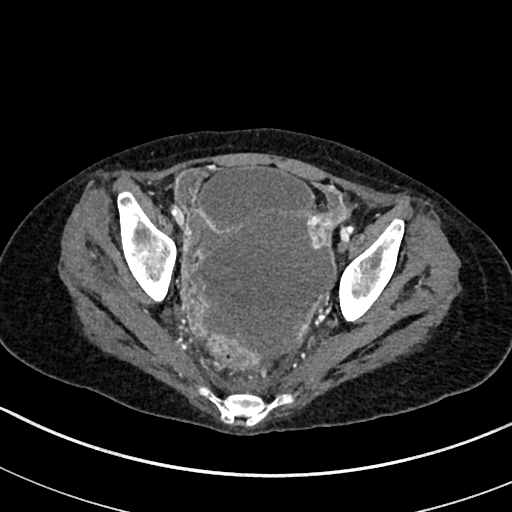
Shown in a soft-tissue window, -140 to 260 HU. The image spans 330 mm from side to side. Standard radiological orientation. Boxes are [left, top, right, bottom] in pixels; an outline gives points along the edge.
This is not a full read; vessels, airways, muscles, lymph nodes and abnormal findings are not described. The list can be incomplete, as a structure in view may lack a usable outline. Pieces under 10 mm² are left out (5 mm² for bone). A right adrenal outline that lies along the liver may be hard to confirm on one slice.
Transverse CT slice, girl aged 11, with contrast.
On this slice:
| Label | Position |
|---|---|
| Urinary bladder | outline 250,166 274,168 299,179 312,194 311,207 299,212 270,210 239,227 223,231 216,228 198,206 201,189 211,177 222,170; about 21.6 cm² on this slice |
| Rectum | [213, 348, 252, 368]; about 2.2 cm² on this slice |
| Uterus and cervix | outline 273,211 318,212 333,219 330,237 336,272 333,285 316,306 301,340 287,355 257,360 231,346 203,345 192,329 182,295 181,272 186,256 206,233 232,232; about 73.5 cm² on this slice |
| Gonad (ovary) | [172, 304, 182, 320] |
| Skeleton | outline 122,192 129,192 152,224 175,245 176,256 170,281 164,297 159,301 148,295 139,284 124,255 118,209 118,196; outline 205,387 208,388 217,399 227,399 230,396 237,394 247,394 258,397 265,404 271,404 278,396 282,394 288,394 291,397 291,401 276,405 270,409 260,420 252,425 248,425 246,422 251,417 244,414 235,415 232,422 228,421 229,418 227,416 222,418 222,414 218,406 213,401 201,394 200,390; outline 395,219 403,222 403,234 393,271 379,295 363,314 352,321 347,320 341,311 339,299 342,274 |
| Outer skin contour | outline 248,128 302,132 360,150 428,186 478,226 510,261 510,356 473,389 414,411 350,425 239,438 129,409 90,391 51,379 1,347 1,248 29,212 48,194 92,164 145,142 196,131 |